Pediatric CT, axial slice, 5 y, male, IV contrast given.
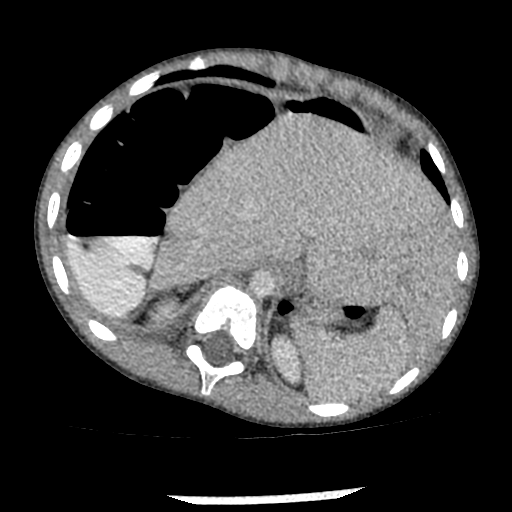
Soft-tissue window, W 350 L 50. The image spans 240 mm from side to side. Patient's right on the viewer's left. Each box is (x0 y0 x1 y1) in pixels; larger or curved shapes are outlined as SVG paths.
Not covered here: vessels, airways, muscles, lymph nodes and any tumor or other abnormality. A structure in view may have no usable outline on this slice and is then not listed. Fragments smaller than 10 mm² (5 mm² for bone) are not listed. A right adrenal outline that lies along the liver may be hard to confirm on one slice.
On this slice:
Large intestine: outline M188 81H218L259 92L277 102L278 112L258 131L218 155L177 198L167 214L146 274L145 295L135 310L124 316L103 315L88 306L79 295L66 257L63 214L72 174L90 142L124 106L156 88Z
Right kidney: (148 296 179 320)
Liver: outline M289 114L315 116L368 138L387 153L416 168L445 204L455 238L453 288L431 349L407 369L409 340L403 313L388 301L372 305L341 303L328 301L314 293L306 280L305 264L310 240L305 236L301 237V250L297 257L263 255L198 279L160 289L149 287L168 219L185 192L222 155L255 136L277 118Z
Right adrenal gland: (176 285 191 298)
Spinal canal: (202 330 233 361)
Left kidney: (271 334 302 383)
Left adrenal gland: (273 316 288 330)
Esophagus: (284 259 302 281)
Spleen: outline M383 306H391L398 312L406 334L405 359L396 378L377 393L356 399L334 400L309 393L304 382L302 355L290 325L291 316L298 314L310 324L323 326L334 334L362 333L373 325L377 310Z
Stomach: outline M297 283H303L311 293L321 300L337 305L341 311V316L334 321L324 324H318L310 321L299 308L292 295L291 286Z
Heart: outline M372 118H379L389 122L406 133L415 146V158L413 160H406L394 155L384 148L373 137L370 131L369 122Z
Left lung: outline M422 152H426L429 155L431 161L435 165L443 181V185L446 190V196H444L439 191L438 188L432 182V180L423 171L420 162V156Z
Skeleton: (47 192 59 227); (52 256 67 293); (61 142 81 171); (89 320 115 340); (90 106 112 129); (130 72 157 94); outline M192 345H195L200 349L204 360L214 368H222L233 362H240L243 368L239 373L225 375L219 378L213 384L210 392L205 395L202 393L203 380L200 369L190 359L186 352L188 348Z; (190 58 203 68); (195 286 255 348); (309 403 347 416); (390 368 418 393); (429 144 444 171); (442 310 456 337); (451 200 463 227); (457 252 468 280)
Outer skin contour: outline M217 48H258L282 52L378 84L407 101L429 120L455 164L473 213L479 249L478 276L471 306L457 338L434 372L405 398L369 418L332 427L275 428L139 383L108 365L77 337L46 287L36 256L34 214L42 177L64 136L98 100L134 74L183 54Z